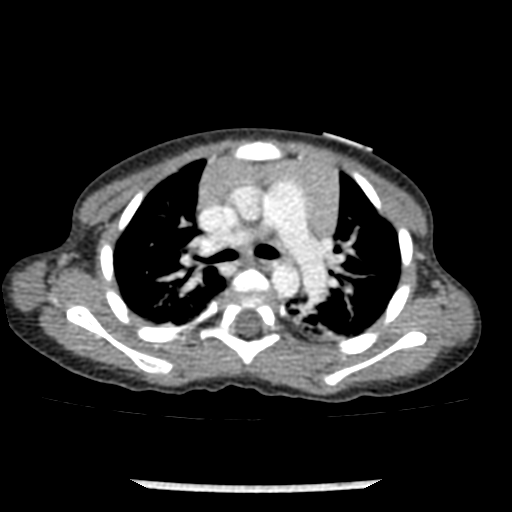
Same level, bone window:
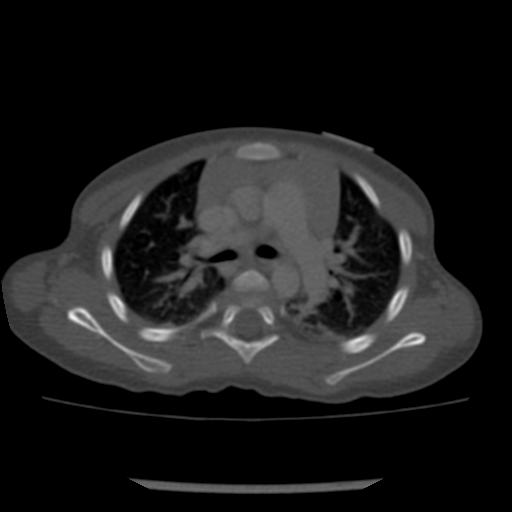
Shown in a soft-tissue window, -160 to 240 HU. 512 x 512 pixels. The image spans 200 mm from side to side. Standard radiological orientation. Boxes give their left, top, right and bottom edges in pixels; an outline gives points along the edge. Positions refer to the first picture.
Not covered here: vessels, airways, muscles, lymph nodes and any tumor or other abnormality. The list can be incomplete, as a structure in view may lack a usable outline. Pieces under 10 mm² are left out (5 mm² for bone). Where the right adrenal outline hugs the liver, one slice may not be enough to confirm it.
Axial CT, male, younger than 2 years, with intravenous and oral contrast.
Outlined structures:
Right lung: outline (197, 159) (205, 163) (196, 211) (198, 232) (188, 246) (185, 261) (198, 269) (209, 264) (214, 266) (225, 278) (226, 286) (198, 315) (185, 322) (147, 321) (127, 306) (119, 292) (114, 276) (114, 246) (148, 192) (164, 177)
Thymus: outline (220, 157) (234, 158) (253, 165) (285, 159) (309, 159) (331, 166) (337, 173) (337, 211) (332, 233) (322, 237) (315, 232) (310, 221) (306, 194) (301, 184) (292, 177) (230, 185) (219, 201) (201, 207) (202, 177) (206, 168)
Vertebral canal: left=236, top=311, right=260, bottom=336
Esophagus: left=250, top=258, right=272, bottom=270
Left lung: outline (343, 176) (357, 185) (376, 213) (392, 227) (399, 250) (397, 282) (383, 310) (369, 325) (348, 331) (328, 325) (320, 312) (320, 306) (336, 291) (352, 292) (346, 279) (346, 262) (354, 254) (354, 238) (344, 240) (337, 231)
Bone: outline (74, 306) (83, 306) (86, 308) (102, 328) (116, 341) (132, 350) (163, 360) (171, 364) (171, 368) (165, 373) (161, 371) (149, 372) (142, 369) (128, 355) (106, 338) (99, 336) (96, 333) (70, 321) (67, 318) (67, 311); left=100, top=245, right=112, bottom=280; left=106, top=291, right=128, bottom=322; left=119, top=193, right=142, bottom=228; left=138, top=326, right=185, bottom=342; left=197, top=302, right=217, bottom=321; outline (230, 304) (240, 307) (239, 311) (228, 326) (227, 331) (230, 335) (245, 342) (261, 340) (273, 334) (278, 336) (277, 340) (260, 350) (248, 363) (246, 363) (234, 349) (221, 339) (213, 335) (208, 335) (203, 338) (200, 335) (203, 331) (213, 330) (221, 326) (224, 312); left=233, top=270, right=268, bottom=291; left=236, top=142, right=279, bottom=159; left=257, top=305, right=274, bottom=325; outline (411, 331) (421, 332) (426, 337) (425, 341) (420, 345) (400, 348) (392, 351) (373, 363) (350, 372) (332, 385) (326, 382) (326, 377) (340, 370) (354, 366) (375, 357) (392, 346) (403, 336); left=340, top=333, right=376, bottom=353; outline (355, 173) (364, 178) (373, 188) (380, 202) (379, 207) (377, 207) (372, 202) (358, 183) (354, 176); left=385, top=286, right=409, bottom=322; left=399, top=229, right=412, bottom=264
Body surface (skin): outline (238, 127) (326, 133) (347, 138) (381, 156) (417, 186) (431, 213) (437, 254) (447, 270) (469, 292) (479, 313) (477, 342) (459, 366) (437, 381) (408, 393) (340, 403) (277, 397) (244, 389) (167, 394) (126, 389) (83, 377) (45, 357) (18, 335) (1, 306) (4, 301) (1, 275) (19, 260) (53, 246) (63, 237) (76, 202) (94, 179) (125, 158) (157, 144) (199, 132)